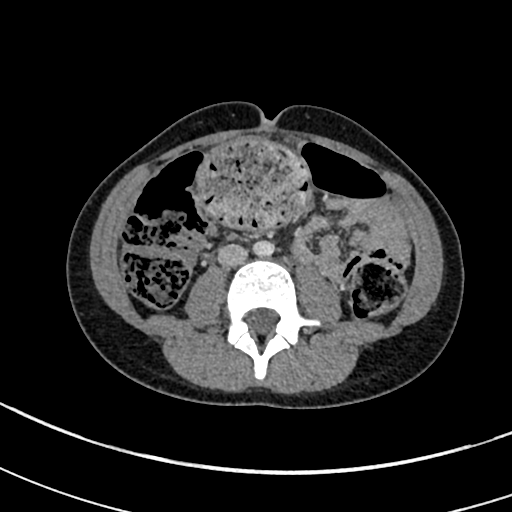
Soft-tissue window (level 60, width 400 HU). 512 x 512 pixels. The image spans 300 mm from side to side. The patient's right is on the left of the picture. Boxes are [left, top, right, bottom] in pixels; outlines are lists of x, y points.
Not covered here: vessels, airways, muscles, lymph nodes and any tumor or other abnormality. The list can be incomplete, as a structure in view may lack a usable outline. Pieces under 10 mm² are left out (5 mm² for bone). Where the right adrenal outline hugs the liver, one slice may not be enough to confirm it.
Pediatric CT, axial slice, 10-year-old female, contrast given.
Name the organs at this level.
Small bowel and large bowel.
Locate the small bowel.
Outline 388,195 397,204 409,230 410,263 405,272 379,259 365,258 352,267 345,283 340,286 312,263 297,261 290,252 289,244 299,229 315,215 322,214 329,226 316,232 306,246 317,255 319,238 325,233 335,232 340,237 339,259 344,262 352,248 348,243 351,231 354,228 364,231 367,225 356,222 346,228 341,227 338,222 348,211 344,208 329,210 324,199 333,196 352,201 371,201.
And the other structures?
- Large bowel: outline 245,134 262,135 292,149 298,141 309,140 337,150 376,170 383,177 387,191 378,198 350,199 318,190 295,223 269,234 250,235 220,225 206,240 186,289 171,308 160,311 139,302 124,286 119,263 120,228 137,190 154,170 168,160 189,150; outline 364,260 377,260 397,270 407,284 407,292 404,299 385,315 360,321 354,319 348,311 347,289 353,269
- Bone: outline 256,261 271,262 282,267 293,284 297,313 305,320 316,320 319,323 301,325 297,331 296,342 290,343 289,347 281,349 268,359 265,375 261,379 255,376 253,358 228,340 232,324 227,300 230,286 242,267 with a hole 259,306 273,308 281,317 275,329 277,333 268,342 262,355 257,352 246,324 241,321 241,317 248,310
- Body surface (skin): outline 232,101 247,102 270,114 291,106 309,105 348,117 394,152 426,184 447,212 459,239 463,260 461,308 444,349 412,381 373,399 321,409 195,403 159,393 123,375 95,350 84,335 70,303 66,280 68,244 84,204 118,165 168,126 205,106